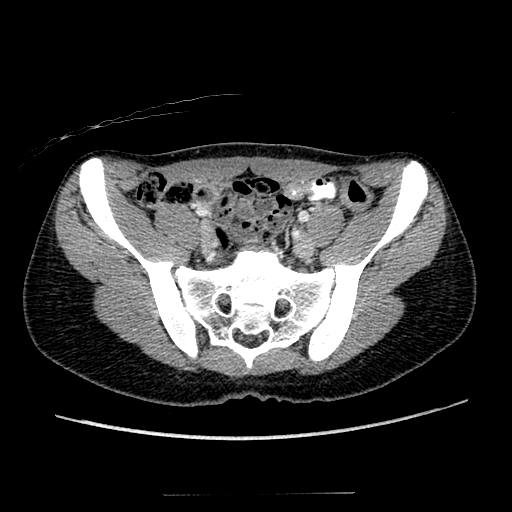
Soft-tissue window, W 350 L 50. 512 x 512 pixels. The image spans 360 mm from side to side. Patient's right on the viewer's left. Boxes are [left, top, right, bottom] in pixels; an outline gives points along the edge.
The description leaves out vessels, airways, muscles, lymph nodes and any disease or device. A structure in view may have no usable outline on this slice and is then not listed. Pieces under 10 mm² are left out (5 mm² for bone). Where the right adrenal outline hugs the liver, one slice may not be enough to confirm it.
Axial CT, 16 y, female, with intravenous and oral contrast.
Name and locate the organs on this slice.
| Structure | Location |
|---|---|
| Small intestine | outline 153,169 161,170 167,179 176,181 219,181 261,175 287,184 303,184 321,176 331,176 336,180 336,192 331,200 310,200 307,195 296,202 286,224 266,245 260,242 241,244 235,240 232,228 211,217 213,206 206,201 162,203 155,207 140,205 135,196 136,187 |
| Large intestine | [213, 224, 233, 252]; [338, 176, 373, 209] |
| Skeleton | outline 93,158 98,159 103,168 106,198 122,235 144,259 172,263 170,273 184,306 186,302 175,274 180,266 198,271 225,269 245,250 270,252 280,265 298,273 316,273 342,263 355,265 386,232 397,203 403,171 411,162 417,162 423,168 427,189 412,220 378,248 364,266 348,328 329,355 314,360 309,354 310,339 325,319 324,313 295,341 258,354 248,367 230,347 214,345 210,341 209,329 192,315 197,347 195,356 176,345 157,311 148,273 127,248 103,231 88,209 79,175 82,165 with a hole 220,293 227,293 232,299 230,311 222,313 215,306 215,299 with a hole 281,297 291,303 292,310 287,316 276,318 273,307 with a hole 234,327 252,337 263,329 270,334 266,342 248,349 232,339 |
| Outer skin contour | outline 222,142 295,144 346,154 408,152 428,162 441,179 453,205 475,270 475,306 462,334 425,364 380,389 348,399 314,403 245,397 201,407 157,405 107,391 49,360 28,333 22,292 38,232 68,169 80,157 96,150 159,154 |